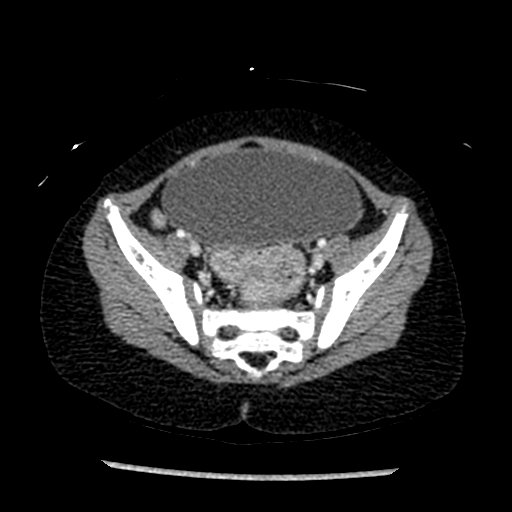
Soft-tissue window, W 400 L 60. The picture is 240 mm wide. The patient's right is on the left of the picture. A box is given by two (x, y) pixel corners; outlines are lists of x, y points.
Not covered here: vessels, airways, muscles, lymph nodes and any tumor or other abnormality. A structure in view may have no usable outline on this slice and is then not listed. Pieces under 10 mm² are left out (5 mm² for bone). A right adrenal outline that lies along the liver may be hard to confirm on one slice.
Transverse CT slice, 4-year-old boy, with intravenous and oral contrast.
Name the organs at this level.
Large intestine, urinary bladder and rectum.
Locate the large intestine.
At (149, 208)-(167, 229); outline (218, 247) (250, 248) (242, 252) (234, 260) (235, 264) (240, 268) (242, 272) (239, 282) (235, 286) (229, 284) (217, 275) (210, 265) (208, 257) (209, 252) (212, 249); about 2.9 cm² on this slice.
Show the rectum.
Outline (281, 245) (293, 246) (304, 254) (305, 274) (298, 291) (284, 302) (255, 301) (241, 297) (238, 290) (244, 277) (244, 271) (237, 260) (252, 250); about 7.3 cm² on this slice.
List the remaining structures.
Urinary bladder: outline (240, 150) (284, 152) (344, 171) (359, 193) (357, 219) (346, 228) (324, 235) (245, 244) (204, 241) (173, 224) (166, 215) (162, 199) (168, 179) (194, 162); about 33.1 cm² on this slice
Skeleton: outline (107, 199) (117, 207) (126, 227) (143, 248) (165, 268) (181, 276) (184, 297) (193, 315) (197, 332) (198, 339) (195, 344) (191, 344) (178, 331) (161, 300) (124, 255) (107, 217) (110, 212) (110, 207) (104, 206); (194, 283)-(201, 303); outline (281, 309) (313, 313) (313, 333) (305, 340) (300, 339) (299, 332) (289, 325) (279, 327) (272, 332) (284, 342) (299, 342) (302, 345) (302, 356) (299, 361) (283, 359) (275, 368) (267, 370) (269, 363) (278, 355) (276, 351) (273, 349) (239, 351) (237, 355) (251, 368) (261, 373) (257, 376) (239, 367) (234, 359) (220, 358) (213, 354) (212, 344) (215, 339) (223, 342) (232, 341) (246, 331) (229, 323) (220, 325) (214, 335) (207, 335) (202, 325) (204, 310) (249, 312); (315, 287)-(324, 307); outline (402, 210) (407, 216) (391, 259) (361, 295) (357, 302) (359, 305) (354, 306) (338, 336) (327, 347) (319, 347) (318, 337) (331, 306) (335, 280) (352, 270) (375, 248) (386, 234) (396, 214)
Outer skin contour: outline (280, 106) (310, 110) (352, 128) (406, 171) (427, 195) (447, 240) (465, 321) (464, 366) (455, 386) (439, 400) (402, 416) (328, 433) (273, 435) (246, 428) (193, 431) (159, 425) (116, 409) (66, 383) (53, 368) (46, 352) (40, 325) (40, 297) (50, 251) (70, 217) (108, 172) (170, 128) (210, 112)